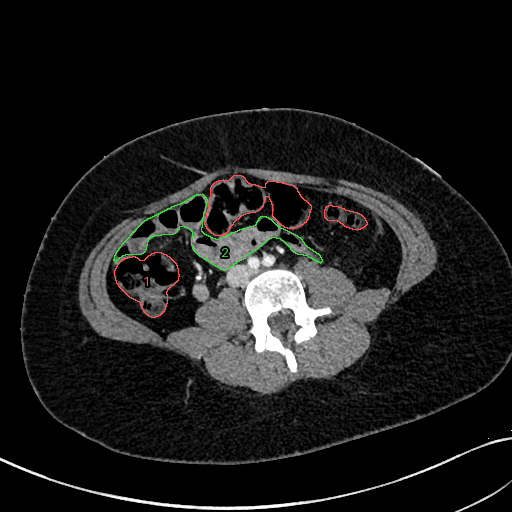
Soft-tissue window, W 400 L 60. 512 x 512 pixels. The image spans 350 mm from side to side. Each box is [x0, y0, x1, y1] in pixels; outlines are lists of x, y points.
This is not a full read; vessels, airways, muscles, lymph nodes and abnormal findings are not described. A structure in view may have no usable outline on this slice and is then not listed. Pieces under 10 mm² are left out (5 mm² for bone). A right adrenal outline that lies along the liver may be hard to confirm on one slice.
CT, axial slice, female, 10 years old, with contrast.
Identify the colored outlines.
1: large intestine
2: small intestine
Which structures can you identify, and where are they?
- Small intestine: outline 196,194 203,194 207,199 201,228 205,234 218,239 252,226 260,216 266,216 279,227 300,237 320,255 322,261 320,263 306,255 297,254 282,240 272,237 245,258 223,270 193,250 192,232 183,226 173,234 151,237 141,254 126,254 113,260 121,244 144,220
- Large intestine: outline 154,252 161,252 169,256 176,263 179,276 178,280 166,292 167,303 164,311 158,316 151,317 143,311 138,301 129,297 118,286 114,270 119,261 124,258 135,256 143,260; outline 233,175 241,175 249,183 262,187 267,181 295,186 300,195 311,205 308,219 297,227 284,227 272,216 272,205 266,196 259,210 242,215 226,233 214,235 204,224 210,187 214,182 228,180; [324, 205, 367, 229]
- Bones: outline 270,270 285,270 292,273 303,288 305,302 309,308 330,310 329,313 314,318 315,334 300,342 297,342 294,336 301,326 295,322 295,314 291,308 282,307 267,317 270,333 293,354 296,363 295,371 290,370 286,357 278,351 268,349 257,351 256,338 251,331 253,321 245,305 246,288 249,282
- Skin surface: outline 256,108 311,110 356,124 422,161 474,207 510,255 510,363 486,387 453,407 302,455 237,465 184,465 143,461 113,453 54,418 39,400 26,372 20,320 26,285 46,229 81,177 123,144 177,122